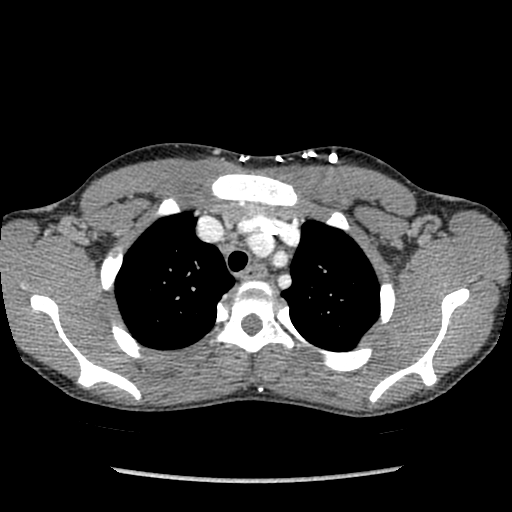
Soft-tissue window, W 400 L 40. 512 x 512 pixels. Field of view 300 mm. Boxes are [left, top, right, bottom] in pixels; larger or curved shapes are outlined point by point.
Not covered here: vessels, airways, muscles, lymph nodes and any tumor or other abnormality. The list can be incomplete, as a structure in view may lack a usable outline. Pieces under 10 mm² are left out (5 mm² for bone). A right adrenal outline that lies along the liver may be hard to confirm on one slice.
CT, axial slice, boy aged 12, IV and oral contrast given.
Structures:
Spinal canal: [242, 314, 261, 333]. The right lung is at outline 178,214 188,214 195,222 193,233 196,238 218,250 233,283 217,300 215,320 204,334 182,347 162,349 145,345 130,330 116,297 116,278 124,258 138,239 162,218. Left lung: outline 310,221 339,230 350,238 369,263 379,290 377,317 351,348 342,351 310,342 292,322 290,305 283,295 292,285 290,269 302,237 302,226. Esophagus at [245, 262, 267, 280]. Bones: outline 33,296 46,296 52,300 57,306 59,323 69,342 94,365 113,372 133,384 139,392 139,397 136,398 128,391 106,381 98,381 91,385 83,385 79,381 81,369 76,356 60,337 51,317 47,313 35,309 31,305 30,300; [101, 256, 121, 288]; outline 115,327 122,329 133,339 137,347 137,356 133,357 121,348 113,333 113,329; [159, 199, 178, 213]; [212, 174, 296, 205]; outline 243,300 266,302 271,306 275,316 280,310 286,308 289,320 298,336 292,333 277,317 274,320 290,337 292,345 289,347 279,342 268,342 260,348 250,351 235,343 220,340 219,335 224,330 228,321 226,319 218,319 218,306 221,305 229,313 235,304 with a hole 252,312 261,318 262,328 255,335 250,336 242,329 240,322 245,315; [241, 282, 269, 292]; [328, 212, 347, 228]; [328, 349, 369, 371]; outline 462,288 466,289 469,295 467,299 457,306 451,313 443,338 431,359 432,368 435,375 435,380 433,383 428,385 417,372 409,372 397,379 373,401 370,396 378,384 396,372 414,364 432,345 442,324 442,301 447,295; [380, 285, 394, 321]. The skin surface is at outline 171,142 203,144 250,155 284,154 323,146 353,148 382,160 423,188 487,207 510,228 511,239 510,298 491,350 438,397 412,408 374,417 344,416 264,401 237,401 174,411 127,411 87,403 63,392 33,370 16,345 1,300 1,220 18,210 63,198 101,166 126,152.